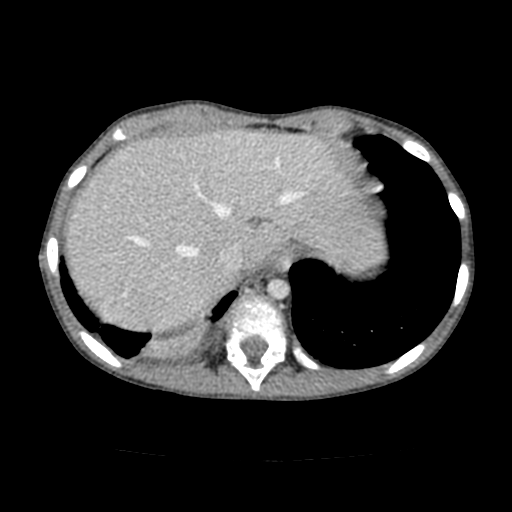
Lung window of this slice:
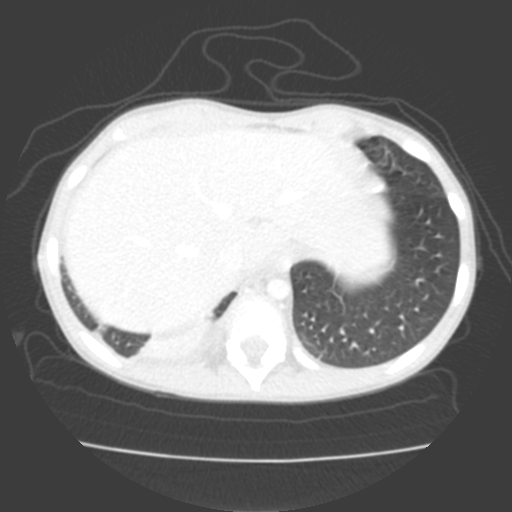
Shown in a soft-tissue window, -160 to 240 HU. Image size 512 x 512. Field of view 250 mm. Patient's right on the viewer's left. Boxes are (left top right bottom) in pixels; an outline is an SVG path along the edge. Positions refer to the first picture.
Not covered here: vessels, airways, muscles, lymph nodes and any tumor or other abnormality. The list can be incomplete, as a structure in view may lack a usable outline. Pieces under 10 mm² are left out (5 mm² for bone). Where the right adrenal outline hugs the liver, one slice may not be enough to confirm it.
Pediatric CT, axial slice, girl, 8 years old, with intravenous contrast.
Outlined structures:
| Structure | Location |
|---|---|
| Spinal canal | (242 338 267 359) |
| Right lung | outline M63 269L71 281L75 293L95 319L97 323V327L95 329L90 330L86 327L72 310L62 289L61 271Z; outline M107 326H112L127 332L146 334L148 335V339L135 354L125 357L117 353L102 338L101 331L104 330Z; (214 293 235 317) |
| Left lung | outline M378 135L424 162L440 181L459 225V266L453 296L446 311L419 342L377 365L336 367L310 353L296 334L292 321L290 269L303 260H316L348 286H356L376 282L392 267L394 260L388 228L391 214L382 194L386 185L371 170L370 162L355 145L360 138Z |
| Esophagus | outline M283 250H291L295 252L298 258L293 260L284 272L280 275L272 270L271 264L275 257Z |
| Liver | outline M224 128L278 133L312 132L324 140L341 160L375 219L386 246L385 261L346 273L307 245L289 242L248 270L204 308L171 328L137 330L105 321L82 298L66 264L64 229L78 194L101 164L136 138L198 135Z |
| Skeleton | (47 238 57 271); (68 166 86 186); outline M82 333L89 335L101 344L119 362V365H112L96 355L84 342L81 335Z; (114 129 125 139); outline M254 303H265L270 306L279 321L274 326L280 329L285 340L283 359L276 362L270 368L261 380L257 390L252 388L249 381L228 359L227 347V343L234 333L233 328H235L244 334L237 343L246 358L244 366L252 369L264 366L261 358L269 346L268 342L259 333H250L242 327L246 321V312L249 306Z; (295 349 315 367); (389 345 423 372); (404 140 429 160); (448 194 464 217); (454 265 468 303) |
| Outer skin contour | outline M179 100H205L267 113L316 106L348 107L403 126L432 148L465 201L472 278L457 321L428 361L401 379L358 393L305 401H265L192 397L142 387L100 369L76 349L58 319L40 268V245L58 186L71 165L115 120L139 108Z |